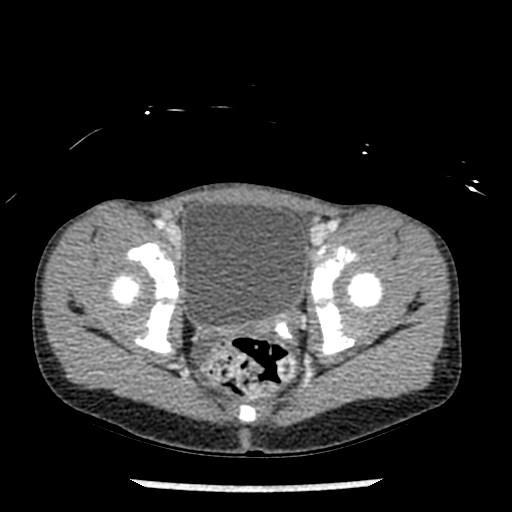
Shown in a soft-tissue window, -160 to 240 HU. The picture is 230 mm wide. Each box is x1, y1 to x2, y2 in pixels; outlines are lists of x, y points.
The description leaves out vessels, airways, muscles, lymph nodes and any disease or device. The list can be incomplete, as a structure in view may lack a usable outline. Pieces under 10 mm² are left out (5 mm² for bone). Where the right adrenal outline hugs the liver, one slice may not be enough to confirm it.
Axial CT image, female, 6 years old, IV and oral contrast given.
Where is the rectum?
Outline [236, 336, 263, 337, 284, 344, 294, 358, 294, 372, 291, 378, 277, 391, 259, 398, 237, 398, 219, 390, 208, 375, 210, 360, 226, 341].
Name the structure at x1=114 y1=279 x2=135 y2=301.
Right femoral head.
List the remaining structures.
- Urinary bladder: outline [199, 203, 263, 205, 279, 208, 294, 217, 303, 227, 307, 239, 308, 287, 304, 297, 277, 313, 231, 327, 203, 328, 196, 325, 185, 305, 182, 218, 190, 207]
- Left femoral head: x1=350 y1=276 x2=380 y2=302
- Other bones: outline [147, 243, 154, 243, 158, 247, 158, 251, 162, 256, 172, 263, 174, 277, 177, 281, 177, 286, 179, 289, 176, 297, 174, 298, 166, 296, 159, 298, 156, 295, 156, 280, 150, 274, 148, 269, 138, 259, 131, 259, 129, 257, 128, 254, 132, 248, 139, 247]; outline [158, 303, 162, 305, 172, 305, 174, 307, 169, 319, 169, 324, 165, 335, 166, 340, 170, 344, 170, 350, 166, 352, 158, 352, 149, 349, 147, 347, 137, 344, 135, 341, 136, 338, 142, 340, 148, 334, 149, 328, 146, 324, 150, 318, 152, 308]; x1=239 y1=405 x2=255 y2=421; outline [340, 247, 344, 249, 345, 253, 349, 252, 352, 255, 353, 259, 348, 261, 344, 256, 342, 258, 341, 261, 343, 263, 343, 266, 338, 271, 338, 275, 331, 283, 332, 296, 318, 297, 316, 300, 311, 291, 311, 285, 314, 278, 314, 270, 318, 267, 325, 268, 326, 262, 328, 260, 338, 262, 339, 260, 337, 258, 337, 253]; outline [330, 303, 338, 309, 338, 313, 340, 316, 339, 323, 342, 325, 342, 327, 339, 327, 336, 330, 340, 332, 341, 336, 352, 338, 354, 342, 349, 347, 337, 352, 326, 354, 324, 352, 323, 347, 323, 332, 316, 310, 323, 309]
- Skin surface: outline [218, 182, 255, 183, 333, 202, 382, 205, 403, 212, 431, 228, 451, 254, 459, 290, 461, 368, 457, 384, 448, 398, 415, 418, 351, 445, 295, 457, 257, 454, 216, 457, 175, 451, 143, 441, 62, 401, 40, 371, 32, 337, 36, 272, 52, 236, 66, 222, 102, 202, 160, 198]